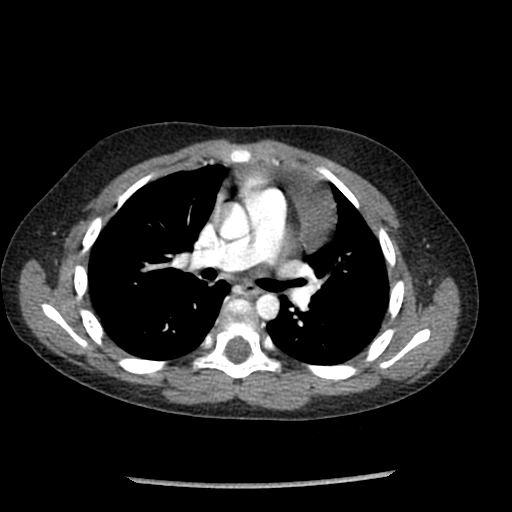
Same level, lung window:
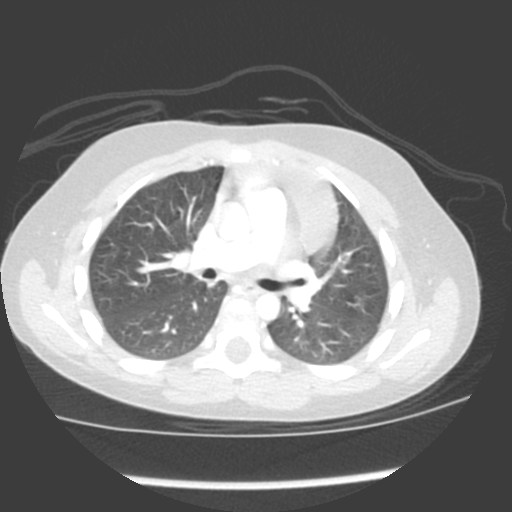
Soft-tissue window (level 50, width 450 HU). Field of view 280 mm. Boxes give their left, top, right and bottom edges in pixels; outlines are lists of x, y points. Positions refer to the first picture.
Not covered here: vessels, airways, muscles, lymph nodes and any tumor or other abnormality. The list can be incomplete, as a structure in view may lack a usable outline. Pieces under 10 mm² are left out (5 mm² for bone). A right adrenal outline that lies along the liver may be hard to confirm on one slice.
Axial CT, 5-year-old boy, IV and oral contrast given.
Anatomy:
Spinal canal: left=225, top=338, right=251, bottom=363
Right lung: outline (206, 166) (222, 166) (225, 170) (213, 207) (191, 248) (164, 253) (164, 261) (145, 259) (138, 270) (147, 274) (174, 268) (192, 274) (208, 287) (223, 280) (227, 284) (227, 292) (213, 324) (196, 347) (169, 359) (135, 355) (109, 335) (94, 306) (88, 277) (92, 250) (103, 230) (138, 190) (171, 174) (191, 172) with a hole (190, 205) (191, 221) (187, 226) (185, 218); left=202, top=268, right=215, bottom=279
Left lung: outline (336, 189) (357, 211) (379, 246) (387, 277) (387, 302) (377, 331) (356, 353) (338, 363) (310, 363) (279, 347) (267, 326) (280, 314) (284, 298) (288, 302) (287, 311) (295, 324) (302, 328) (304, 322) (300, 314) (310, 310) (312, 297) (350, 258) (350, 251) (341, 253) (321, 276) (308, 262) (313, 254) (324, 255) (334, 242) (340, 217) (334, 195)
Thymus: left=231, top=164, right=272, bottom=182
Esophagus: left=242, top=282, right=260, bottom=295
Bones: outline (43, 304) (50, 305) (61, 316) (72, 331) (86, 342) (86, 345) (82, 346) (63, 327) (48, 317) (44, 313) (42, 307); left=74, top=266, right=86, bottom=298; outline (82, 311) (90, 312) (101, 327) (99, 343) (96, 342) (87, 332) (83, 324) (83, 319) (81, 315); left=82, top=219, right=100, bottom=250; outline (147, 176) (150, 176) (148, 180) (137, 188) (119, 206) (118, 198) (136, 182); left=120, top=358, right=161, bottom=374; outline (233, 323) (249, 324) (251, 326) (259, 337) (258, 342) (260, 350) (269, 360) (279, 364) (278, 370) (257, 369) (244, 377) (232, 377) (216, 367) (195, 366) (194, 363) (198, 359) (208, 356) (215, 349) (218, 334) (225, 331) (227, 327) with a hole (235, 335) (241, 335) (246, 339) (250, 343) (253, 353) (253, 355) (246, 361) (236, 365) (222, 355) (225, 344); left=206, top=336, right=210, bottom=344; left=230, top=300, right=247, bottom=310; left=231, top=150, right=249, bottom=161; left=265, top=338, right=271, bottom=347; left=311, top=365, right=354, bottom=380; outline (323, 168) (336, 177) (353, 194) (358, 203) (357, 206) (331, 180) (320, 171); outline (387, 330) (392, 331) (392, 335) (388, 344) (377, 357) (372, 360) (369, 360) (368, 356) (371, 345); left=379, top=230, right=395, bottom=264; outline (424, 329) (427, 329) (429, 331) (429, 337) (425, 341) (414, 346) (387, 367) (384, 368) (380, 365) (383, 362) (386, 362) (394, 357) (408, 344) (418, 332); left=390, top=282, right=403, bottom=316
Skin surface: outline (171, 121) (222, 126) (329, 126) (367, 136) (400, 156) (459, 231) (473, 260) (478, 286) (477, 320) (460, 357) (433, 382) (394, 403) (352, 415) (306, 421) (203, 418) (157, 411) (95, 391) (46, 363) (20, 339) (10, 323) (1, 298) (2, 253) (27, 213) (90, 147) (127, 128)